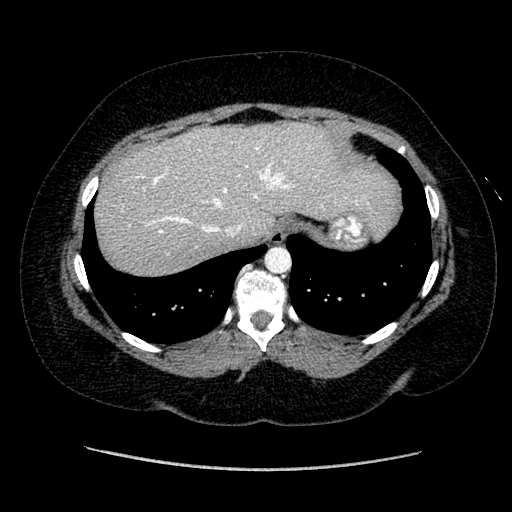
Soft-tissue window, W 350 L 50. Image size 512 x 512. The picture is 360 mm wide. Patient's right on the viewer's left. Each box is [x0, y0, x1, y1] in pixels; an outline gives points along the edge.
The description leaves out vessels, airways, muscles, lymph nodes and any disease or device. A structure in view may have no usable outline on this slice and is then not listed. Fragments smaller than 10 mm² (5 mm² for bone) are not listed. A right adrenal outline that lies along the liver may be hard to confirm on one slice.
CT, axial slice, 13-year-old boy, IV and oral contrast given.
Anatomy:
Spinal canal: [252, 311, 270, 326]. Right lung: outline 89,209 99,255 115,272 134,278 165,278 231,252 259,246 264,251 237,271 227,306 208,331 181,341 149,341 123,329 100,302 90,284 82,258 with a hole 175,303 183,304 184,308 173,312 169,306. The left lung is at outline 388,149 406,161 423,189 429,213 431,250 427,272 410,303 379,328 366,333 336,333 321,329 303,319 292,303 289,239 301,236 324,250 341,254 363,252 381,244 398,227 404,213 404,189 400,180 379,157. Esophagus: outline 287,213 294,213 296,217 295,220 285,228 282,242 270,242 268,240 275,223 283,215. Liver at outline 272,121 317,126 328,135 341,166 374,163 391,174 399,187 401,208 397,220 380,240 374,241 366,218 355,209 347,209 328,220 287,211 275,218 269,233 261,239 173,273 133,274 115,267 104,257 96,235 94,212 102,183 117,163 141,148 199,128 248,126. Stomach at [327, 211, 369, 250]. The bones are at outline 77,256 79,256 83,264 83,269 85,272 85,277 88,285 86,288 81,283 75,271 74,260; outline 93,178 97,178 97,187 89,201 84,205 82,202 82,196 86,186; outline 124,333 130,334 158,350 149,351 139,348 127,341 123,336; [226, 310, 231, 320]; [236, 271, 284, 351]; [289, 308, 296, 319]; outline 391,323 395,324 395,328 389,335 383,339 372,343 364,342 364,340 368,337; outline 434,262 437,262 437,273 430,288 423,295 422,292 426,278 430,267; [426, 184, 438, 217]. The skin surface is at outline 274,50 298,50 340,58 392,80 415,100 468,168 485,200 497,256 493,312 479,354 462,375 440,389 416,396 396,395 363,415 323,427 295,429 269,424 211,427 165,411 132,411 81,397 57,380 43,364 28,333 22,311 20,252 28,216 44,178 98,103 130,78 159,66 192,58.